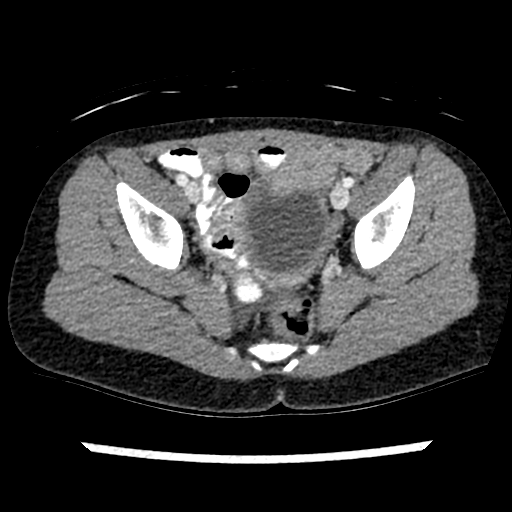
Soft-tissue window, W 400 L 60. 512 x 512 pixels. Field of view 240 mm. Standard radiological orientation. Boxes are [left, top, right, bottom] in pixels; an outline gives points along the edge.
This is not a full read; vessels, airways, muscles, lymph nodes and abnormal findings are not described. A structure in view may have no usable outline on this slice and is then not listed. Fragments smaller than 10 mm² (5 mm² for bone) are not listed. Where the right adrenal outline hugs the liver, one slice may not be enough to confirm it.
Transverse CT slice, girl, 5 years old, contrast-enhanced.
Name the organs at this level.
Small bowel, bladder and rectum.
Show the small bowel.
Outline 263,138 311,149 361,148 370,151 374,160 361,175 340,170 326,193 313,188 282,191 263,188 255,193 243,211 240,226 241,252 247,264 257,275 271,281 287,281 304,274 310,277 296,289 279,291 254,304 240,306 231,298 228,282 202,249 194,218 194,209 202,198 198,182 177,169 162,166 157,157 164,150 177,146 225,151.
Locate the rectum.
Outline 295,295 309,295 315,299 313,335 309,341 303,343 290,341 277,335 271,329 269,324 269,315 273,306 279,300.
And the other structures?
Bladder: outline 265,190 277,193 311,190 324,203 329,221 328,240 315,263 300,275 285,279 266,277 257,272 245,256 245,213 255,197
Bone: outline 120,183 129,186 173,217 178,223 183,241 176,267 169,269 152,263 139,251 130,236 118,204 116,188; outline 260,344 287,344 292,346 294,349 291,353 280,359 265,360 257,356 251,350 253,347; [286, 361, 296, 370]; outline 407,177 413,182 414,196 411,214 403,236 386,259 372,267 364,267 357,257 354,246 356,226 363,216 381,203
Body surface (skin): outline 218,116 303,116 403,126 432,134 470,158 485,175 510,216 510,301 485,361 471,371 439,383 364,405 323,410 279,408 254,413 209,413 128,397 52,373 29,360 12,331 7,293 28,219 53,173 79,150 108,134 153,124